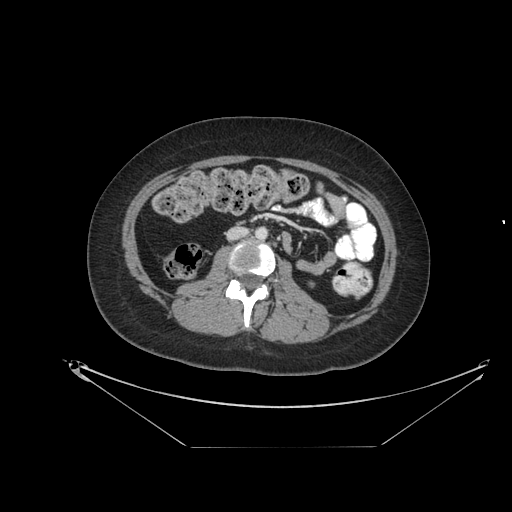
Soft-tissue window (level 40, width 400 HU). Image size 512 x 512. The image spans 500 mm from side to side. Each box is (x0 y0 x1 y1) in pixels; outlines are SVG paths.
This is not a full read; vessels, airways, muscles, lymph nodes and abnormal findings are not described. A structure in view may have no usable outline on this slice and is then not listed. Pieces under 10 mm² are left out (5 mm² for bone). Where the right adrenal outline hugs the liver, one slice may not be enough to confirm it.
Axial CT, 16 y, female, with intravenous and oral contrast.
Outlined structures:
- Large bowel: outline M257 165H265L276 172L290 168L307 176L308 192L288 203L279 200L263 210H258L250 203L240 215L216 211L209 204L200 214L184 223L160 214L152 207V198L157 193L195 170L209 175L215 168L222 167L251 174Z; outline M183 242H192L199 245L207 252V258L202 268L194 278H169L163 269L162 261L169 252Z; (316 181 323 191); outline M349 261H356L366 267L372 277L371 289L368 293L359 299H356L352 295H341L337 293L332 287V278L335 272Z
- Vertebral canal: outline M244 274L258 276L260 279L259 284L253 288L246 287L241 281V276Z
- Small bowel: outline M327 191L337 196L346 195L349 203L361 204L365 209L367 220L375 227L376 238L372 245L373 256L370 260L362 261L356 258L346 260L338 257L333 265L321 274L315 275L296 268V262L302 259L315 263L320 261L328 251H332L338 239L350 231L346 219L341 218L326 227L305 215L284 213L270 208L276 204L284 208L296 207Z; outline M283 231L288 232L291 237L292 253L290 255L285 251L282 244Z
- Left kidney: (309 281 314 286)
- Bone: outline M233 279L239 283L240 288L245 292V294L248 297L259 287L265 286L267 290L266 295L262 299L256 300L253 304L247 327L244 324V305L242 301L239 299L230 298L226 296V290L229 283Z; outline M262 244L268 246L271 250L275 264L273 270L264 276L258 275L251 271L252 269L257 268L261 265L262 261L260 257L259 246Z
- Body surface (skin): outline M224 116H282L334 126L376 150L403 182L427 233L429 282L415 321L393 346L378 357L349 369L295 377L203 369L132 345L119 336L101 315L90 288L86 248L92 214L103 191L117 172L154 140L181 126Z